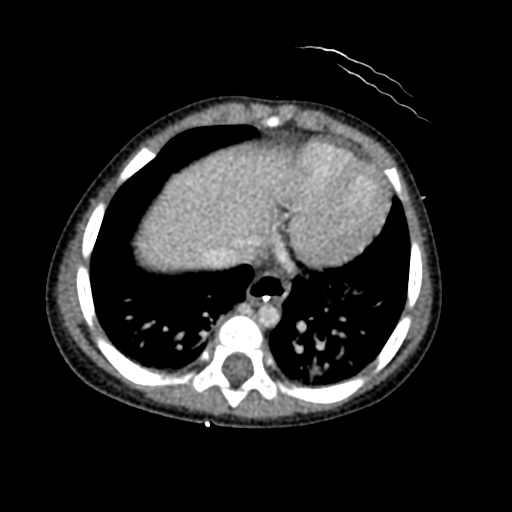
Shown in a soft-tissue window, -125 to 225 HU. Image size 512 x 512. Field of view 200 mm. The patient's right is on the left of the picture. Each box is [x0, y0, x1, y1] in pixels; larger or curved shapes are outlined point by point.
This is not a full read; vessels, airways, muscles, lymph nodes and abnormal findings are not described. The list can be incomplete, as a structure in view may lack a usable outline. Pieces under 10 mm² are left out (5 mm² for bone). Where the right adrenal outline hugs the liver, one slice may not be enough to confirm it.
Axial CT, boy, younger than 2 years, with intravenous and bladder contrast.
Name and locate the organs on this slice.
Right lung: outline 210,126 243,126 251,128 254,133 196,156 169,173 131,229 126,241 130,262 140,274 165,280 176,281 198,274 222,274 242,266 251,271 251,278 242,299 215,316 207,311 201,313 208,323 205,327 196,328 197,338 190,345 184,342 186,331 180,329 165,349 155,353 146,350 143,339 135,350 126,349 112,339 102,325 92,293 92,254 104,216 119,189 173,138 194,128 with a hole 152,318 156,320 153,326 138,334 133,333; 22.5 cm²
Liver: outline 259,139 297,146 281,170 273,195 269,225 271,251 266,261 258,267 244,262 205,270 156,272 144,269 134,256 134,234 170,180 183,168 208,154; 22.6 cm²
Spinal canal: [222, 351, 253, 383]
Esophagus: [245, 271, 289, 305]; 1.8 cm²
Left lung: outline 395,199 401,203 407,224 409,269 405,302 385,343 374,358 356,373 334,382 321,378 323,367 317,363 312,363 298,375 286,374 274,358 269,337 282,318 283,304 294,282 341,267 359,256 380,233; 20.9 cm²
Heart: outline 315,132 339,136 360,147 391,184 393,200 379,232 355,257 336,267 290,275 284,271 272,247 274,205 286,166; 19.5 cm²
Bones: [77, 268, 93, 324]; [82, 205, 103, 255]; outline 100,340 110,345 132,363 148,372 157,374 163,380 166,378 170,380 173,380 175,378 182,379 188,375 189,377 186,381 178,383 171,382 157,385 144,385 135,383 120,373 105,356 98,344; [121, 148, 154, 178]; outline 235,316 249,318 257,326 261,335 257,349 262,353 263,369 275,385 276,393 269,399 253,387 233,406 219,385 210,385 198,391 193,382 194,378 212,362 216,348 222,344 219,336 222,326 with a hole 233,351 242,351 247,354 251,358 254,368 254,374 244,383 242,392 229,390 227,388 228,382 220,370 225,357; outline 359,379 362,382 352,393 340,400 329,403 308,401 291,395 280,388 280,386 282,386 288,390 292,390 294,388 320,389 338,384 344,384 346,382; [378, 318, 409, 369]; [385, 168, 400, 191]; [408, 244, 422, 305]
Skin surface: outline 231,95 309,101 345,111 389,139 415,181 432,232 440,270 438,321 430,345 412,373 387,396 358,411 321,422 279,428 217,426 162,416 120,402 86,384 69,367 55,343 47,315 47,278 60,235 83,194 121,148 148,125 185,106